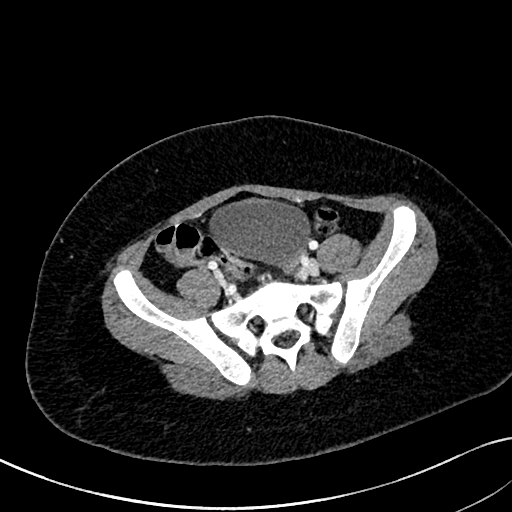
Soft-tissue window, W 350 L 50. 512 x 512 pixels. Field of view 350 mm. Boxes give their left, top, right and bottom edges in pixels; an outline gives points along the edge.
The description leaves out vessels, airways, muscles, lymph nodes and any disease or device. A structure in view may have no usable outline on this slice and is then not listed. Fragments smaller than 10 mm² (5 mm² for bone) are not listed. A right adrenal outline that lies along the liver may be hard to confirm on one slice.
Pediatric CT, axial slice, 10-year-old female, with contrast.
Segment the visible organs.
Small bowel: left=154, top=223, right=198, bottom=267
Large bowel: outline (206, 232) (222, 249) (228, 253) (254, 264) (256, 268) (255, 275) (250, 279) (243, 281) (231, 279) (225, 274) (218, 261) (212, 258) (199, 257) (198, 246) (202, 235); left=312, top=206, right=341, bottom=236
Bladder: outline (249, 198) (284, 202) (295, 206) (307, 217) (309, 236) (291, 273) (273, 264) (230, 251) (211, 233) (208, 223) (216, 210) (229, 202)
Bone: outline (123, 270) (127, 270) (131, 274) (146, 299) (164, 313) (183, 321) (205, 318) (216, 336) (249, 367) (250, 376) (247, 382) (238, 384) (228, 379) (207, 357) (186, 340) (134, 313) (124, 303) (114, 284) (114, 278); outline (274, 282) (302, 286) (338, 282) (341, 286) (341, 297) (328, 315) (331, 322) (324, 333) (317, 329) (317, 309) (307, 301) (297, 305) (294, 317) (309, 328) (309, 339) (299, 347) (293, 369) (280, 355) (265, 354) (259, 344) (255, 345) (253, 354) (247, 352) (238, 344) (237, 337) (224, 333) (212, 320) (214, 313) with a hole (255, 315) (261, 316) (266, 322) (259, 337) (247, 328) (248, 322) with a hole (292, 328) (300, 332) (300, 337) (294, 344) (285, 348) (273, 344) (272, 338) (275, 335); outline (402, 206) (409, 208) (414, 213) (415, 233) (412, 242) (377, 287) (362, 322) (357, 345) (348, 360) (342, 362) (333, 355) (332, 346) (346, 306) (348, 282) (367, 277) (377, 267) (392, 238) (394, 210)
Body surface (skin): outline (265, 115) (285, 116) (348, 130) (417, 156) (444, 175) (510, 238) (510, 379) (473, 401) (357, 447) (265, 467) (237, 469) (217, 465) (193, 467) (151, 463) (121, 457) (69, 437) (43, 414) (34, 401) (24, 365) (40, 269) (62, 222) (101, 176) (138, 150) (191, 128)